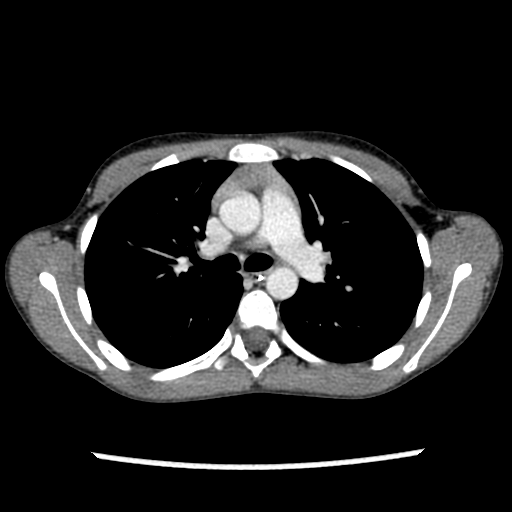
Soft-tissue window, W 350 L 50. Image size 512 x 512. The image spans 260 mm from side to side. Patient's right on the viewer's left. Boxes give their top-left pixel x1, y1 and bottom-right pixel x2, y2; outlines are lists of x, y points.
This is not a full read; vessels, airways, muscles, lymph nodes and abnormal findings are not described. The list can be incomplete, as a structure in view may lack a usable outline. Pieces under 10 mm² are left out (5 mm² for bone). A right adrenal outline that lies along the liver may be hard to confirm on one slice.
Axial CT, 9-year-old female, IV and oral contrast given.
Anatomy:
| Organ or tissue | Where |
|---|---|
| Spinal canal | x1=243 y1=326 x2=269 y2=351 |
| Right lung | outline [188, 160, 234, 163, 231, 172, 211, 196, 203, 237, 194, 239, 194, 247, 202, 260, 211, 261, 232, 254, 239, 263, 236, 271, 243, 289, 231, 321, 212, 347, 176, 365, 152, 367, 127, 357, 96, 322, 86, 291, 86, 252, 100, 217, 127, 187, 150, 172] with a hole [179, 255, 187, 255, 193, 265, 177, 276, 170, 265]; 59.7 cm² |
| Left lung | outline [288, 158, 327, 160, 373, 184, 399, 210, 415, 236, 423, 265, 422, 291, 415, 314, 395, 343, 366, 360, 341, 363, 320, 357, 298, 343, 281, 319, 280, 304, 296, 292, 300, 281, 322, 283, 326, 266, 331, 262, 330, 253, 319, 240, 310, 242, 306, 238, 298, 198, 275, 166, 277, 161]; 52.6 cm² |
| Thymus | outline [266, 162, 270, 163, 293, 191, 282, 185, 272, 183, 259, 183, 235, 188, 218, 199, 212, 198, 219, 187, 238, 167, 243, 164]; 3.3 cm² |
| Esophagus | x1=249 y1=271 x2=269 y2=286 |
| Bones | outline [42, 272, 47, 272, 53, 276, 61, 304, 69, 322, 86, 346, 104, 363, 105, 368, 101, 369, 97, 365, 92, 357, 83, 348, 70, 331, 67, 324, 64, 321, 55, 296, 42, 285, 39, 280, 39, 276]; x1=77 y1=288 x2=91 y2=323; x1=80 y1=216 x2=96 y2=251; outline [99, 340, 109, 344, 116, 349, 122, 355, 129, 368, 121, 369, 115, 366, 102, 353, 98, 346]; x1=152 y1=154 x2=177 y2=169; outline [227, 330, 229, 330, 231, 336, 231, 341, 229, 345, 207, 367, 197, 369, 183, 376, 169, 380, 157, 380, 152, 378, 154, 375, 164, 370, 189, 362, 206, 353, 223, 338]; x1=230 y1=144 x2=277 y2=161; x1=231 y1=335 x2=247 y2=360; x1=239 y1=291 x2=276 y2=329; outline [272, 341, 274, 341, 277, 344, 280, 353, 277, 357, 263, 367, 260, 372, 255, 376, 253, 372, 245, 364, 245, 362, 251, 366, 258, 366, 265, 362, 268, 359, 266, 352]; outline [284, 331, 297, 345, 317, 358, 319, 361, 310, 361, 298, 355, 282, 339]; outline [334, 158, 339, 158, 358, 167, 367, 174, 370, 180, 336, 162]; outline [398, 345, 403, 346, 403, 350, 394, 361, 381, 369, 372, 368, 374, 364, 374, 358, 376, 356]; outline [463, 263, 468, 263, 471, 266, 470, 273, 463, 278, 456, 286, 448, 312, 441, 325, 417, 359, 416, 366, 409, 371, 405, 371, 403, 368, 404, 366, 424, 344, 441, 317, 452, 290, 454, 272, 457, 267]; x1=416 y1=292 x2=430 y2=326; x1=417 y1=234 x2=430 y2=266 |
| Skin surface | outline [299, 130, 346, 134, 377, 146, 396, 159, 433, 201, 446, 208, 476, 214, 497, 233, 502, 247, 502, 265, 493, 297, 473, 331, 447, 357, 400, 387, 367, 399, 246, 394, 193, 402, 149, 403, 119, 395, 70, 367, 51, 354, 32, 334, 4, 285, 1, 274, 4, 260, 22, 236, 65, 216, 76, 205, 97, 169, 114, 152, 136, 140, 171, 132] |